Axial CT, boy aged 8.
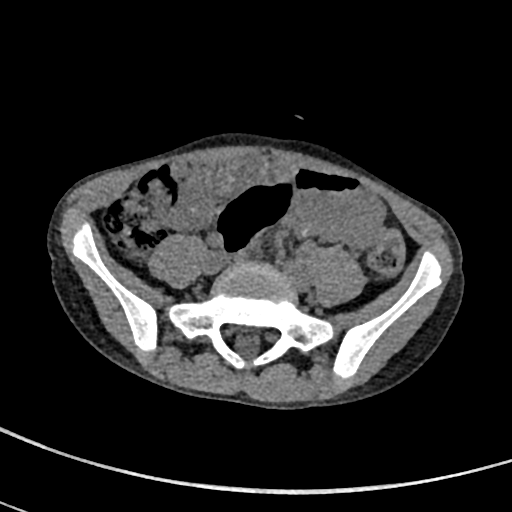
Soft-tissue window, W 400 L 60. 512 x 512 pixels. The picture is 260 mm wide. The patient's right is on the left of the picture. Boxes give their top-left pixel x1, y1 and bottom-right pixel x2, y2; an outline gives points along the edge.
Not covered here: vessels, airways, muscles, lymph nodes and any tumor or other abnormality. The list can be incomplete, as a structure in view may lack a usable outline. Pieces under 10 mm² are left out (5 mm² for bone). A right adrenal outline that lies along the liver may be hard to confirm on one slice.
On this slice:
| Organ or tissue | Where |
|---|---|
| Large intestine | outline [161, 162, 171, 165, 179, 183, 180, 196, 174, 207, 161, 213, 162, 221, 169, 230, 168, 235, 158, 243, 144, 266, 136, 266, 124, 260, 114, 250, 102, 228, 100, 214, 109, 202, 124, 193, 149, 167]; outline [270, 181, 290, 181, 293, 184, 293, 198, 288, 211, 281, 220, 245, 249, 235, 254, 226, 253, 220, 245, 216, 230, 218, 210, 245, 188]; x1=364 y1=227 x2=406 y2=281; about 27.1 cm² on this slice |
| Small intestine | outline [254, 152, 272, 154, 303, 168, 356, 178, 386, 205, 385, 231, 363, 255, 337, 243, 290, 236, 281, 263, 254, 259, 250, 252, 253, 245, 279, 224, 292, 208, 295, 183, 290, 178, 255, 181, 227, 198, 217, 208, 213, 219, 216, 248, 208, 247, 206, 239, 196, 231, 175, 231, 167, 226, 163, 213, 173, 210, 182, 197, 182, 187, 172, 162, 226, 161]; about 33.3 cm² on this slice |
| Skeleton | outline [84, 224, 89, 226, 95, 248, 109, 273, 128, 291, 147, 303, 155, 312, 156, 339, 153, 349, 143, 350, 136, 344, 126, 313, 117, 296, 92, 268, 73, 253, 74, 237]; outline [221, 294, 230, 298, 269, 300, 276, 304, 286, 300, 302, 314, 328, 323, 331, 326, 331, 337, 305, 351, 290, 346, 279, 356, 255, 364, 256, 359, 275, 345, 281, 337, 281, 331, 273, 326, 224, 322, 219, 327, 221, 338, 244, 363, 242, 367, 236, 367, 216, 349, 207, 334, 190, 338, 170, 317, 173, 306, 201, 304]; outline [425, 252, 429, 252, 440, 267, 440, 283, 419, 297, 378, 336, 364, 354, 353, 374, 347, 377, 337, 374, 334, 371, 336, 357, 348, 331, 380, 316, 401, 298, 414, 279] |
| Outer skin contour | outline [235, 131, 302, 139, 325, 146, 432, 208, 451, 227, 459, 243, 463, 265, 463, 293, 459, 309, 437, 349, 406, 380, 373, 397, 327, 407, 281, 410, 205, 399, 167, 389, 123, 369, 91, 346, 71, 323, 54, 291, 47, 246, 50, 218, 66, 191, 82, 178, 100, 170, 150, 158, 204, 136] |